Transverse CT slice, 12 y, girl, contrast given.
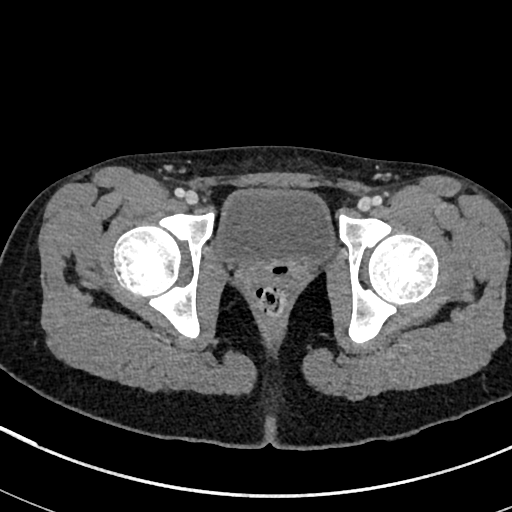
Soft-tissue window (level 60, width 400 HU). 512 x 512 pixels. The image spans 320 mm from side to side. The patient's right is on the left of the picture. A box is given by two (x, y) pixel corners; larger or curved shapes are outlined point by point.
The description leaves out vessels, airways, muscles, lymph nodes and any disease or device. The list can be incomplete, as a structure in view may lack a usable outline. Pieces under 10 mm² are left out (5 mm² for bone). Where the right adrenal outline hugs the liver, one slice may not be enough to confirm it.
Anatomy:
| Label | Position |
|---|---|
| Right femoral head | outline (138, 226) (155, 226) (162, 229) (173, 238) (180, 251) (176, 281) (158, 294) (144, 296) (129, 291) (119, 283) (114, 274) (114, 245) (125, 232) |
| Urinary bladder | outline (260, 188) (304, 190) (317, 194) (330, 217) (334, 239) (332, 253) (321, 261) (291, 258) (247, 262) (222, 260) (217, 253) (216, 238) (226, 198) (236, 190) |
| Rectum | outline (260, 284) (280, 289) (284, 292) (287, 299) (285, 311) (279, 322) (273, 327) (265, 323) (250, 294) (251, 289) (254, 286) |
| Left femoral head | outline (396, 234) (408, 234) (425, 241) (433, 249) (438, 260) (439, 275) (433, 290) (413, 303) (397, 304) (384, 299) (374, 290) (369, 278) (368, 266) (372, 252) (383, 240) |
| Other bones | outline (210, 212) (214, 215) (212, 231) (201, 247) (195, 294) (199, 333) (191, 338) (178, 331) (160, 311) (149, 303) (152, 298) (156, 298) (159, 294) (174, 287) (185, 287) (193, 277) (188, 241) (179, 239) (161, 226) (159, 222) (165, 217) (180, 213) (204, 215); outline (342, 214) (355, 219) (375, 218) (391, 228) (373, 246) (364, 248) (357, 277) (358, 283) (364, 290) (370, 290) (396, 310) (385, 319) (379, 331) (372, 338) (361, 343) (355, 342) (348, 333) (352, 314) (352, 290) (349, 250) (339, 233) (339, 217) |
| Outer skin contour | outline (265, 145) (299, 146) (367, 158) (430, 164) (460, 174) (510, 204) (510, 401) (485, 407) (408, 437) (348, 449) (315, 452) (273, 447) (230, 449) (150, 439) (97, 423) (46, 401) (1, 371) (1, 246) (24, 210) (43, 190) (65, 176) (119, 156) |